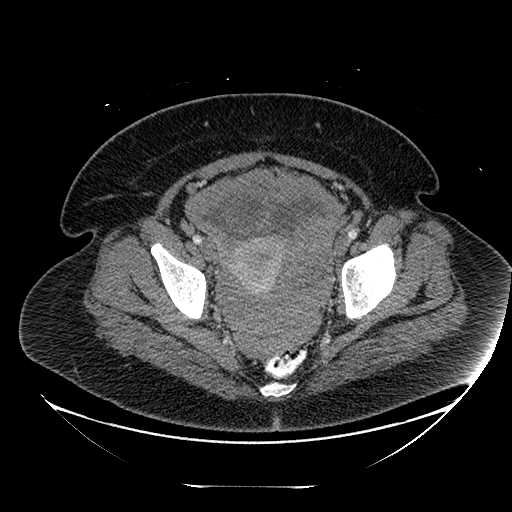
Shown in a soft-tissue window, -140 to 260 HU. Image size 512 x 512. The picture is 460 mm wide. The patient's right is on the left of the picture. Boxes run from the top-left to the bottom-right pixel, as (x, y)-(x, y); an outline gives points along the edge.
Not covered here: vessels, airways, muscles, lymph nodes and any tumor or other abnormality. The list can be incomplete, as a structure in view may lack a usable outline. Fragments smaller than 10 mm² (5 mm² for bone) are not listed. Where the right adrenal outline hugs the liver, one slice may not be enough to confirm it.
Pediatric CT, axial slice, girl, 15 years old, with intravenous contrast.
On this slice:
Bladder: (219, 186)-(271, 229). Rectum at (264, 346)-(307, 379). Uterus with cervix: outline (259, 236) (280, 236) (288, 242) (288, 245) (277, 270) (272, 288) (265, 293) (255, 294) (251, 293) (235, 277) (225, 261) (225, 255) (235, 242). Bone at outline (156, 243) (159, 243) (179, 261) (196, 268) (203, 274) (206, 281) (206, 291) (204, 306) (199, 318) (187, 316) (174, 304) (162, 280) (158, 263) (151, 252) (152, 246); (261, 383)-(295, 395); outline (382, 244) (388, 246) (394, 258) (396, 275) (392, 289) (370, 311) (360, 317) (350, 318) (346, 314) (341, 279) (342, 268) (350, 259). Body surface (skin) at outline (241, 92) (320, 96) (355, 106) (392, 125) (422, 151) (435, 170) (438, 188) (426, 203) (459, 221) (510, 263) (511, 287) (500, 332) (489, 361) (469, 387) (423, 399) (371, 421) (335, 431) (296, 437) (226, 437) (178, 429) (123, 411) (85, 393) (26, 355) (19, 340) (19, 318) (27, 294) (46, 271) (77, 251) (86, 241) (84, 237) (65, 234) (60, 220) (69, 188) (90, 156) (118, 131) (157, 110) (197, 98).